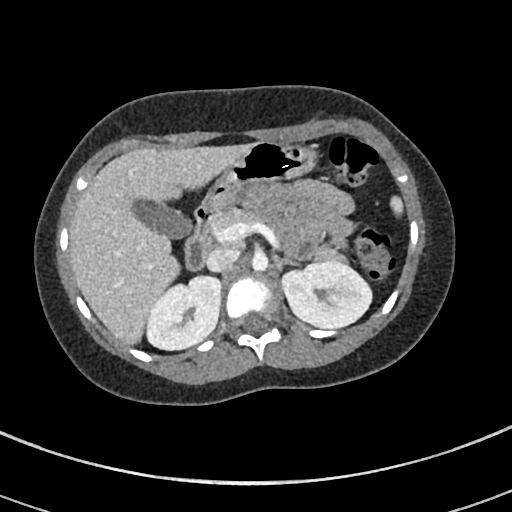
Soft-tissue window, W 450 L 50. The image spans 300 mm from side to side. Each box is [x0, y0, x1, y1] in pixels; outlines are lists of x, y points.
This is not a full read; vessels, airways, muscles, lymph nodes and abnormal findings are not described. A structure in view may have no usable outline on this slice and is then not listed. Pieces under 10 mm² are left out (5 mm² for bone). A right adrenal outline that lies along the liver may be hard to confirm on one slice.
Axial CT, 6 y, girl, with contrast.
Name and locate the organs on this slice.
[{"structure": "vertebral canal", "location": ["[242, 310, 268, 335]"]},
{"structure": "liver", "location": ["outline 247,143 250,145 237,158 200,187 186,190 169,200 140,195 131,201 129,213 132,218 171,244 171,254 179,262 180,269 149,308 138,342 124,343 105,326 86,300 71,265 70,229 86,188 108,162 134,150"], "area": "area 56.5 cm²"},
{"structure": "gallbladder", "location": ["[131, 197, 192, 239]"], "area": "area 5.7 cm²"},
{"structure": "spleen", "location": ["[389, 194, 404, 219]"], "area": "area 1.0 cm²"},
{"structure": "stomach", "location": ["outline 266,141 292,143 310,149 314,155 311,169 290,179 248,183 241,189 237,201 224,209 214,209 201,203 201,199 211,185 230,165 254,144"], "area": "area 13.1 cm²"},
{"structure": "pancreas", "location": ["outline 231,209 242,210 257,220 257,223 254,224 239,221 230,223 221,230 221,237 225,241 235,242 243,240 245,242 245,247 242,250 232,248 209,249 207,245 207,230 211,219 214,215", "outline 326,243 343,254 347,258 349,264 340,260 329,259 315,261 314,257 318,249 321,245"], "area": "area 5.3 cm²"},
{"structure": "duodenum", "location": ["outline 199,205 202,205 216,212 209,218 205,229 205,263 199,270 190,271 185,266 183,244 184,240 192,234 196,228 197,221 193,214 193,211"], "area": "area 4.1 cm²"},
{"structure": "small bowel", "location": ["outline 305,179 326,182 350,193 354,210 347,217 360,226 349,236 346,249 340,249 326,239 309,258 300,260 283,253 272,231 241,204 241,199 246,188 255,184"], "area": "area 22.1 cm²"},
{"structure": "large bowel", "location": ["[327, 134, 379, 187]", "[354, 224, 397, 281]"], "area": "area 13.4 cm²"},
{"structure": "left adrenal", "location": ["[269, 250, 301, 272]"]},
{"structure": "right kidney", "location": ["outline 196,276 212,276 220,282 220,305 215,328 207,337 190,347 175,350 155,347 148,341 146,335 148,317 153,306 164,292 177,284 187,285"], "area": "area 14.5 cm²"},
{"structure": "left kidney", "location": ["outline 325,261 341,262 351,267 372,292 371,303 365,312 357,320 343,327 323,329 300,319 292,312 282,286 282,276 285,273"], "area": "area 16.2 cm²"},
{"structure": "bone", "location": ["[60, 229, 68, 249]", "[76, 297, 90, 318]", "[77, 178, 87, 189]", "[130, 350, 151, 361]", "[198, 340, 213, 351]", "[227, 278, 269, 317]", "outline 274,328 278,331 280,336 276,341 268,342 264,346 261,359 251,346 238,343 238,339 240,336 244,334 250,335 258,339 265,333 270,332", "[310, 329, 334, 337]", "[382, 292, 397, 313]", "[398, 175, 407, 181]", "[410, 222, 418, 244]"]},
{"structure": "body surface (skin)", "location": ["outline 282,84 333,88 362,99 392,122 429,161 447,194 455,231 453,272 437,315 422,337 398,360 379,371 336,385 265,389 204,405 143,403 102,389 75,366 61,347 46,319 36,284 36,227 59,171 82,138 101,119 132,100 170,91"]}]